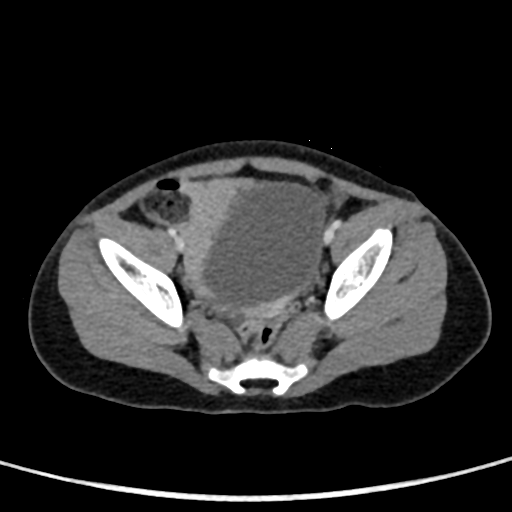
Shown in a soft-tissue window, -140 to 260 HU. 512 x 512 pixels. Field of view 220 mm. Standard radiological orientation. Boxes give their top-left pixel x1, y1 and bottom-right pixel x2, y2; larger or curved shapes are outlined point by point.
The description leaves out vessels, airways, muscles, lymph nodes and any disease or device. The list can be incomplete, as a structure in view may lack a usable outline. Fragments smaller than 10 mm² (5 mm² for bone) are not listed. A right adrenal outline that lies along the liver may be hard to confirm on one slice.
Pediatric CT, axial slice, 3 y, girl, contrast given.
On this slice:
| Label | Position |
|---|---|
| Small intestine | outline [214, 178, 249, 178, 258, 181, 241, 187, 226, 204, 199, 270, 199, 282, 207, 295, 197, 297, 186, 276, 185, 244, 178, 231, 181, 226, 193, 219, 195, 210, 195, 197, 184, 185, 184, 182]; x1=313 y1=180 x2=340 y2=207; 7.2 cm² |
| Large intestine | x1=139 y1=178 x2=193 y2=227; outline [293, 298, 298, 300, 301, 304, 300, 309, 295, 315, 286, 319, 281, 325, 275, 325, 272, 323, 262, 323, 253, 333, 246, 336, 242, 335, 238, 331, 238, 325, 245, 317, 262, 320, 273, 318, 278, 315, 284, 309, 287, 303]; 5.3 cm² |
| Urinary bladder | outline [265, 182, 297, 184, 321, 197, 325, 219, 317, 262, 310, 278, 297, 292, 260, 305, 228, 307, 216, 300, 202, 284, 204, 258, 235, 194, 247, 186]; 22.3 cm² |
| Rectum | x1=253 y1=324 x2=277 y2=349 |
| Uterus and cervix | x1=242 y1=298 x2=287 y2=318 |
| Bones | outline [104, 238, 119, 244, 171, 280, 181, 306, 182, 321, 178, 327, 159, 318, 115, 276, 100, 249, 100, 241]; outline [252, 359, 259, 361, 269, 360, 290, 369, 294, 369, 303, 364, 307, 371, 303, 376, 292, 382, 281, 394, 274, 392, 273, 390, 279, 385, 279, 382, 277, 379, 272, 377, 247, 377, 241, 379, 239, 381, 239, 385, 244, 391, 237, 393, 224, 384, 211, 379, 209, 376, 212, 368, 222, 373, 229, 372, 244, 362]; outline [378, 229, 387, 229, 391, 233, 390, 253, 382, 272, 375, 283, 352, 307, 339, 317, 331, 319, 326, 313, 325, 305, 334, 273, 342, 262] |
| Skin surface | outline [250, 138, 310, 146, 373, 170, 414, 194, 461, 242, 485, 285, 491, 307, 491, 326, 481, 349, 447, 383, 422, 399, 397, 407, 347, 407, 285, 415, 208, 415, 140, 409, 93, 397, 67, 387, 43, 365, 30, 336, 29, 300, 41, 264, 69, 222, 100, 192, 141, 168, 196, 146] |